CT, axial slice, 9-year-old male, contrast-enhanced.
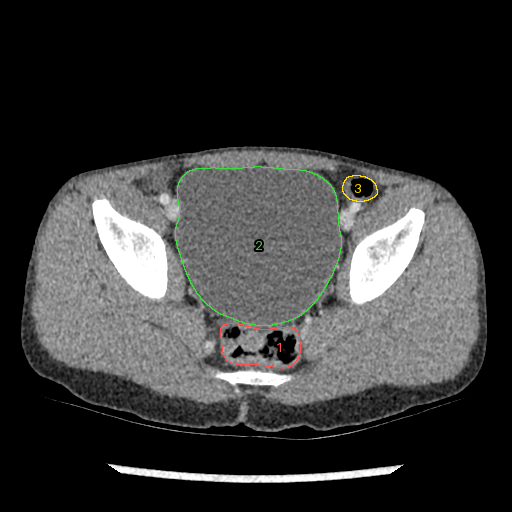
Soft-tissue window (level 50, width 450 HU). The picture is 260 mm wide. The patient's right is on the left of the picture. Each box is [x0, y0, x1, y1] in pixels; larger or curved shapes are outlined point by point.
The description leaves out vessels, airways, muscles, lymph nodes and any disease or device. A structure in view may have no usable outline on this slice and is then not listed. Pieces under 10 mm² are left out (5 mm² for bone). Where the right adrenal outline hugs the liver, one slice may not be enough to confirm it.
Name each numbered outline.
1: rectum
2: urinary bladder
3: large intestine
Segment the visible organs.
[{"structure": "large intestine", "location": ["outline 352,175 365,176 371,179 376,185 377,194 374,197 364,201 356,201 349,199 343,193 342,185 346,177"]},
{"structure": "urinary bladder", "location": ["outline 254,166 306,170 326,180 336,195 341,235 337,263 318,298 301,315 272,325 244,323 207,305 190,283 175,240 179,217 177,185 187,171"]},
{"structure": "rectum", "location": ["outline 226,323 237,323 259,329 294,328 300,341 300,352 297,360 292,365 283,368 257,364 236,364 227,361 222,352 220,337 220,328"]},
{"structure": "skeleton", "location": ["outline 104,198 119,214 152,229 161,238 165,246 168,268 166,290 160,298 145,296 134,289 109,258 99,238 92,212 93,202", "outline 238,371 272,373 277,375 289,376 290,378 283,383 275,386 271,384 250,384 242,382 232,384 227,380 216,376 218,373 233,373", "outline 413,207 424,213 424,223 409,263 396,280 377,297 359,304 354,302 349,293 349,270 356,246 365,237 402,218"]},
{"structure": "outer skin contour", "location": ["outline 232,146 284,146 337,154 424,176 445,187 455,197 469,217 479,241 487,313 483,360 474,378 462,390 445,399 384,419 340,429 278,432 240,427 201,429 156,423 92,405 33,368 21,340 24,288 36,231 56,192 71,178 90,170"]}]